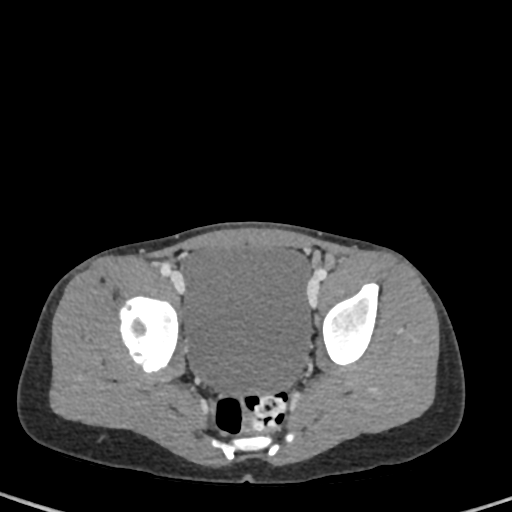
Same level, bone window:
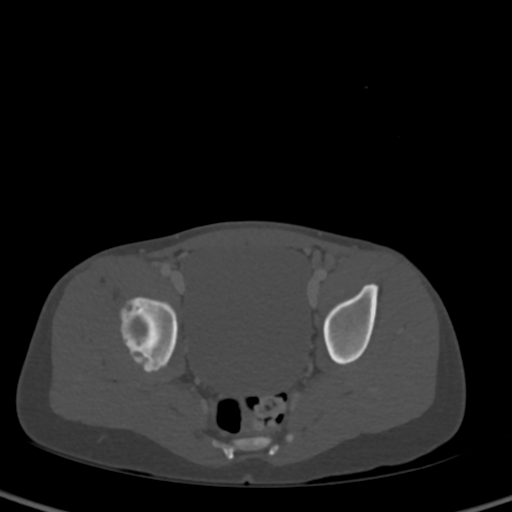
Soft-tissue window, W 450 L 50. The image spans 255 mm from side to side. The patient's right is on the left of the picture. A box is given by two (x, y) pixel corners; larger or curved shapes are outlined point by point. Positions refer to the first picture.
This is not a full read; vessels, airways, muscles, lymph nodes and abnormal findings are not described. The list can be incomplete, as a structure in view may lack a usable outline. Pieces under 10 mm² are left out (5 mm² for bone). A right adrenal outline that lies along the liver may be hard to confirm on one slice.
Axial CT image, boy, 5 years old, with contrast.
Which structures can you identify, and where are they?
[{"structure": "bladder", "location": ["outline (262, 247) (293, 250) (309, 263) (311, 274) (305, 290) (309, 308) (307, 361) (297, 379) (287, 387) (269, 392) (220, 391) (204, 382) (190, 361) (184, 326) (186, 283) (182, 260) (199, 249)"]},
{"structure": "rectum", "location": ["outline (278, 391) (286, 391) (289, 395) (287, 418) (276, 434) (227, 437) (220, 435) (213, 428) (210, 418) (210, 399) (213, 400) (220, 394) (263, 395)"]},
{"structure": "bone", "location": ["outline (138, 296) (167, 302) (177, 318) (178, 330) (174, 350) (166, 365) (156, 371) (146, 372) (142, 365) (134, 360) (120, 331) (121, 309) (127, 301)", "outline (259, 436) (269, 438) (269, 443) (263, 447) (256, 449) (242, 449) (236, 447) (233, 451) (233, 457) (231, 459) (229, 459) (226, 456) (221, 447) (215, 446) (212, 443) (213, 441) (215, 441) (219, 444) (233, 446) (235, 440) (243, 438) (254, 438)", "(269, 445)-(278, 455)", "(287, 435)-(292, 440)", "outline (369, 283) (374, 283) (378, 287) (376, 315) (369, 342) (356, 360) (344, 365) (338, 364) (330, 357) (326, 349) (323, 338) (324, 319) (335, 305) (354, 296) (365, 284)"]},
{"structure": "body surface (skin)", "location": ["outline (244, 221) (288, 223) (372, 242) (399, 253) (419, 270) (447, 312) (461, 356) (464, 409) (452, 435) (431, 451) (405, 463) (287, 486) (209, 485) (166, 480) (136, 471) (83, 463) (37, 444) (20, 421) (17, 389) (38, 318) (60, 279) (78, 264) (110, 248) (209, 224)"]}]